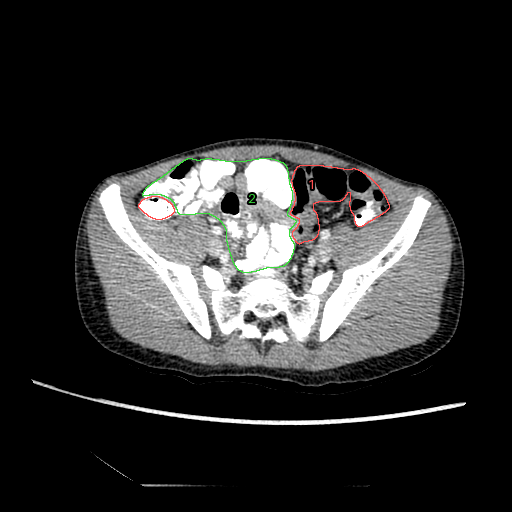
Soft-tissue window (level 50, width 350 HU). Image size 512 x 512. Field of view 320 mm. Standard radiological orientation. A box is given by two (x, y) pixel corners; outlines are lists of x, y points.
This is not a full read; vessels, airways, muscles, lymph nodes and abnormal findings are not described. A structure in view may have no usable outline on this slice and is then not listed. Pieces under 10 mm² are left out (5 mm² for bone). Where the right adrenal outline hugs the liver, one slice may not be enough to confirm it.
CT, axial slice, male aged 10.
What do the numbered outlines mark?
1: large intestine
2: small intestine
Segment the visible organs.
Large intestine: outline (151, 196) (159, 196) (166, 199) (172, 204) (174, 212) (171, 215) (162, 219) (155, 219) (148, 216) (138, 207) (138, 204) (142, 199); outline (299, 165) (358, 169) (379, 186) (389, 208) (364, 225) (357, 226) (349, 206) (349, 192) (340, 201) (316, 202) (313, 209) (318, 218) (318, 234) (314, 239) (299, 244) (292, 236) (299, 219) (290, 214) (295, 200) (291, 179). Small intestine at outline (187, 158) (226, 161) (271, 158) (286, 165) (292, 190) (287, 214) (296, 222) (289, 230) (294, 249) (285, 265) (242, 272) (232, 261) (226, 230) (217, 218) (208, 213) (179, 214) (169, 198) (160, 194) (142, 195) (148, 185). Skeleton at outline (112, 184) (119, 186) (119, 195) (125, 212) (141, 239) (165, 260) (189, 267) (197, 284) (198, 296) (207, 310) (210, 327) (208, 338) (192, 325) (155, 270) (111, 226) (99, 198) (101, 193); outline (205, 265) (221, 274) (224, 290) (233, 294) (256, 280) (259, 275) (255, 272) (267, 268) (274, 270) (273, 279) (283, 283) (297, 297) (310, 292) (312, 280) (317, 276) (331, 270) (332, 277) (325, 290) (317, 295) (317, 315) (302, 340) (296, 337) (289, 326) (284, 311) (260, 317) (250, 309) (243, 313) (243, 323) (255, 326) (260, 336) (241, 337) (240, 328) (226, 334) (220, 329) (211, 303) (213, 291) (206, 285) (203, 277) (202, 267); (263, 329)-(287, 342); outline (418, 196) (430, 204) (412, 244) (396, 262) (370, 284) (368, 290) (335, 330) (326, 339) (320, 340) (319, 329) (325, 303) (341, 283) (343, 273) (351, 267) (369, 261) (388, 244) (401, 227) (414, 199). The outer skin contour is at outline (238, 138) (279, 138) (320, 144) (424, 186) (443, 203) (459, 235) (464, 285) (455, 331) (435, 354) (408, 369) (371, 381) (305, 387) (253, 377) (199, 378) (154, 369) (108, 351) (93, 338) (80, 314) (74, 277) (78, 227) (92, 192) (106, 178) (119, 172) (214, 142).